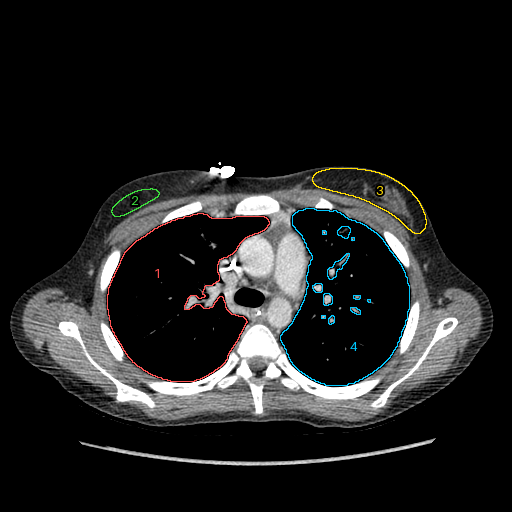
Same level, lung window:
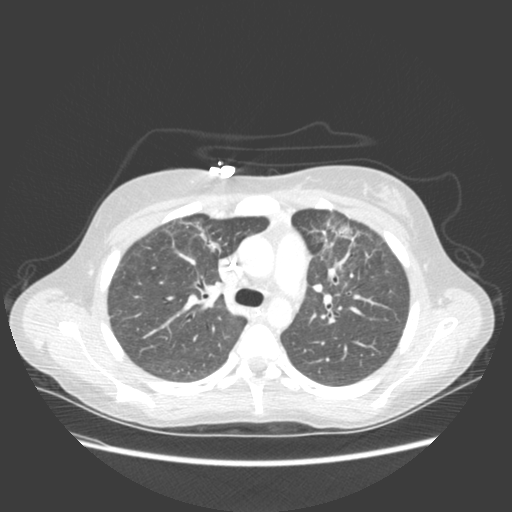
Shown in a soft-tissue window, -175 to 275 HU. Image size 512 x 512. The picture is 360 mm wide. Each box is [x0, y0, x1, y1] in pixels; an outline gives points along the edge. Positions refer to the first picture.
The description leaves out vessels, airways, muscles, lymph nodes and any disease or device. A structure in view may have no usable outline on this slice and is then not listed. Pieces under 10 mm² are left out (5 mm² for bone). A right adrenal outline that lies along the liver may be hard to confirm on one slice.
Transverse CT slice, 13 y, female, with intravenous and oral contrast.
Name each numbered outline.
1: right lung
2: right breast
3: left breast
4: left lung
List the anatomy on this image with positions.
| Organ or tissue | Where |
|---|---|
| Spinal canal | [249, 357, 266, 373] |
| Right lung | outline 197,213 212,218 264,216 269,224 264,230 246,237 232,254 220,259 217,265 219,280 204,287 204,297 191,295 184,306 188,309 200,304 208,308 222,296 232,314 246,319 227,359 200,379 170,381 143,370 123,350 110,326 108,287 124,252 136,240 171,220 |
| Left lung | outline 305,208 336,210 376,232 401,264 409,285 409,309 397,346 380,367 347,385 325,385 299,371 280,340 280,335 300,308 308,285 306,275 312,256 292,225 292,215 with a hole 342,226 350,229 346,238 337,233 with a hole 347,253 346,261 330,279 327,270 with a hole 316,283 322,285 320,292 312,287 with a hole 325,293 332,297 332,302 327,305 323,303 |
| Esophagus | [250, 308, 265, 321] |
| Right breast | outline 150,188 156,189 159,192 157,197 124,215 114,216 112,214 112,207 123,197 137,190 |
| Left breast | outline 329,168 371,170 398,181 419,201 425,214 425,228 420,233 414,233 393,215 368,201 316,186 312,181 313,175 |
| Bones | outline 62,321 71,321 78,327 78,331 80,333 80,337 86,352 101,368 123,384 146,394 154,403 153,407 150,407 147,404 137,400 119,401 116,397 116,385 92,364 85,354 81,344 75,338 71,336 66,336 60,331 58,326 59,323; outline 114,252 117,252 119,254 119,259 109,282 102,289 100,287 101,273 108,258; outline 102,324 107,326 121,348 122,355 119,360 114,357 105,342 101,331; outline 232,353 235,354 238,358 237,362 224,376 226,378 234,376 235,380 233,383 226,387 222,388 216,382 210,389 198,392 196,394 178,395 163,394 155,390 151,386 153,383 157,382 191,383 202,380 223,367; outline 195,202 199,202 201,204 201,208 199,210 164,221 165,217 170,212; [236, 196, 279, 214]; [236, 360, 252, 377]; outline 257,324 261,324 269,330 280,352 285,355 289,364 303,376 317,384 338,388 369,380 377,380 377,382 367,392 355,398 347,399 323,398 306,391 301,386 290,388 282,381 286,378 291,378 276,363 276,357 272,358 261,355 243,357 238,353 237,350 243,336 252,326; [250, 384, 262, 413]; [265, 363, 280, 377]; [316, 198, 331, 208]; outline 449,317 454,317 457,320 458,322 455,327 445,337 440,338 430,348 425,358 417,369 391,390 383,405 379,407 374,407 371,405 394,382 396,382 407,374 417,363 432,340 438,324 442,320; outline 385,232 388,232 393,235 404,247 409,260 408,265 405,265 393,251 384,236; outline 416,303 419,308 416,329 406,350 402,352 401,339 404,334 404,330 408,321 410,311 413,305 |
| Skin surface | outline 330,166 375,170 406,186 423,206 447,257 482,290 491,307 491,331 484,344 455,379 424,401 393,417 362,427 315,427 296,421 230,421 156,427 120,419 84,403 33,365 19,350 11,323 17,301 29,288 70,259 100,207 121,186 143,176 174,170 202,170 210,178 227,182 247,176 280,176 |